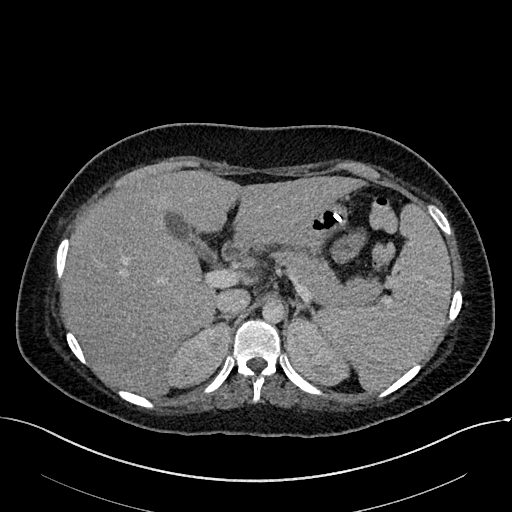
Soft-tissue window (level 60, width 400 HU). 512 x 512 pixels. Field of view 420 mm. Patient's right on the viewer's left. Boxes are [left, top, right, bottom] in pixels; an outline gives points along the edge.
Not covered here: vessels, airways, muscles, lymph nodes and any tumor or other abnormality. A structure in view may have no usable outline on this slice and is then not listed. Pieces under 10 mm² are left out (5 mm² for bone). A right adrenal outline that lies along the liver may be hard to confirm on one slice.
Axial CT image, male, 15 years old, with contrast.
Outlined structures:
Vertebral canal: [247, 357, 267, 372]
Liver: outline 173,171 203,172 238,186 285,183 314,176 354,178 366,184 292,225 273,229 234,231 241,203 238,200 228,209 221,229 198,235 183,212 163,208 160,216 166,233 193,252 199,276 213,289 215,302 211,323 187,337 170,355 165,369 169,390 161,397 152,398 112,387 96,374 66,325 61,289 70,242 81,215 106,196 151,176
Gallbladder: outline 164,210 172,210 178,212 186,218 191,226 193,234 215,253 217,258 214,263 209,263 201,258 188,245 174,238 168,232 162,216 162,212
Spleen: outline 407,204 415,204 422,209 443,240 450,265 450,299 439,336 427,354 388,386 370,392 361,385 357,370 327,340 313,318 320,310 330,307 387,306 393,301 400,257 407,241 400,231 399,220
Stomach: outline 334,201 345,203 350,207 350,225 346,231 337,232 320,254 307,251 301,246 284,246 262,254 247,255 242,244 233,239 236,233 288,228 306,220
Pancreas: outline 292,247 299,247 310,254 324,258 341,282 346,283 354,276 376,276 380,282 379,296 368,305 321,305 317,303 310,288 304,282 294,279 287,266 278,264 269,255 275,250
Duodenum: [221, 241, 242, 261]
Small bowel: [329, 226, 367, 264]
Large bowel: [369, 194, 398, 233]; [372, 240, 395, 272]
Right adrenal: [217, 314, 231, 322]
Left adrenal: outline 299,302 312,306 314,310 314,315 312,315 307,308 303,308 295,317 292,317 296,310 296,304
Right kidney: outline 218,322 225,322 229,325 230,337 227,350 215,370 206,380 199,384 186,388 172,387 166,378 171,357 187,340
Left kidney: outline 299,317 306,317 311,320 325,340 347,363 349,373 340,382 332,385 314,382 305,377 292,362 287,343 288,328 290,323
Bone: [56, 240, 68, 275]; outline 69,333 75,338 80,347 84,362 81,361 72,351 67,340 67,335; outline 121,391 140,396 147,400 151,404 151,406 146,407 128,401 120,395 119,393; outline 228,357 230,357 233,360 233,364 228,374 215,389 207,392 205,390 206,388 220,373; [234, 321, 279, 375]; outline 261,377 263,378 263,382 259,391 259,397 255,400 253,386 254,383; outline 281,354 286,355 287,360 293,370 302,379 318,390 319,393 310,393 303,390 288,377 280,361; outline 417,365 419,366 419,369 412,378 393,391 385,395 381,395 391,385 414,366; outline 431,206 436,207 444,216 449,226 449,233 440,227 430,213; [450, 292, 461, 319]
Body surface (skin): outline 178,122 254,127 351,126 396,140 426,160 465,205 479,233 489,265 495,323 479,364 460,383 408,413 364,429 325,437 159,433 101,413 69,397 41,377 20,352 16,340 16,305 30,249 48,213 76,173 99,152 143,130